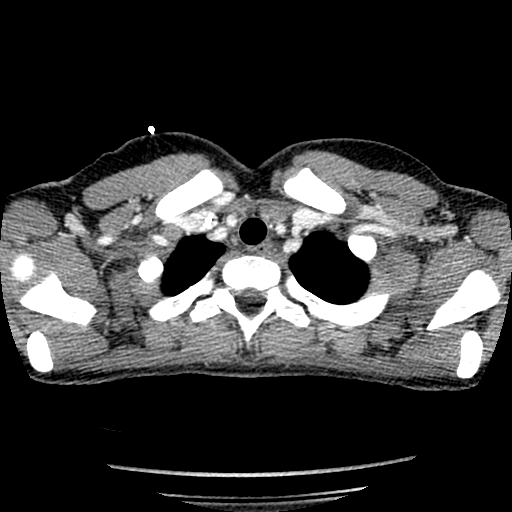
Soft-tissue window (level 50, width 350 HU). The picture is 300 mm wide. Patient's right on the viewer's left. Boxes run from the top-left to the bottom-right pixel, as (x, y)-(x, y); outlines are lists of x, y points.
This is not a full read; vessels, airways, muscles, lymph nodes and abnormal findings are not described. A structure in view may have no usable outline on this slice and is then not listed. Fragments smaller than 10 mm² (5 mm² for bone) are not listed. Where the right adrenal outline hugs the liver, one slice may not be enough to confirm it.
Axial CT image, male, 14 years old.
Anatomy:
Right lung: outline (190, 236) (201, 236) (210, 242) (220, 244) (222, 251) (210, 267) (194, 283) (177, 293) (167, 293) (164, 290) (165, 267) (181, 241). The spinal canal is at outline (246, 289) (257, 290) (265, 297) (264, 305) (257, 311) (247, 312) (243, 310) (237, 303) (237, 296). The esophagus is at (239, 240)-(270, 255). Left lung: outline (320, 232) (328, 234) (345, 246) (365, 267) (367, 274) (365, 286) (352, 301) (334, 303) (323, 299) (302, 285) (290, 267) (290, 259) (302, 248) (304, 241) (309, 236). Bones at outline (23, 257) (30, 260) (32, 267) (31, 273) (22, 277) (16, 274) (14, 267) (16, 265) (16, 260); outline (53, 273) (59, 280) (62, 289) (69, 296) (86, 301) (94, 308) (95, 312) (85, 325) (68, 322) (58, 317) (32, 310) (20, 302) (29, 290) (43, 282) (45, 278); outline (35, 331) (38, 331) (44, 336) (50, 351) (52, 367) (51, 369) (46, 371) (40, 371) (35, 368) (30, 362) (28, 356) (27, 339); outline (153, 256) (156, 257) (162, 263) (162, 270) (150, 282) (146, 282) (140, 277) (138, 269) (142, 262) (147, 261); outline (202, 280) (211, 282) (210, 290) (207, 293) (198, 295) (190, 305) (181, 313) (168, 318) (164, 321) (155, 319) (153, 317) (151, 311) (157, 304) (165, 299) (180, 294); outline (202, 170) (209, 170) (220, 180) (222, 184) (221, 190) (200, 204) (175, 215) (170, 221) (160, 217) (156, 213) (159, 201) (166, 194) (189, 181); outline (244, 256) (262, 257) (277, 265) (279, 279) (274, 286) (288, 301) (301, 307) (309, 320) (305, 326) (296, 326) (284, 319) (277, 314) (276, 308) (260, 322) (249, 339) (246, 338) (238, 318) (219, 306) (218, 313) (204, 320) (192, 320) (190, 313) (197, 303) (210, 298) (218, 289) (226, 289) (229, 292) (236, 309) (248, 320) (252, 320) (264, 310) (271, 286) (265, 289) (247, 286) (238, 290) (224, 281) (222, 271) (225, 265) (230, 260); outline (304, 168) (308, 168) (316, 177) (335, 190) (342, 197) (345, 205) (341, 212) (329, 214) (292, 197) (285, 191) (284, 184) (290, 178) (295, 177); outline (292, 276) (303, 289) (329, 304) (343, 306) (353, 304) (371, 295) (384, 294) (386, 295) (386, 301) (381, 311) (370, 320) (359, 325) (346, 327) (311, 313) (305, 303) (292, 296) (286, 285) (287, 281); outline (352, 236) (369, 236) (375, 242) (375, 253) (368, 260) (365, 260) (356, 255) (350, 249) (348, 245) (348, 240); outline (476, 270) (482, 271) (491, 278) (499, 294) (497, 302) (462, 320) (441, 326) (440, 328) (428, 329) (427, 327) (438, 309) (454, 295) (464, 280); outline (469, 331) (473, 331) (479, 336) (482, 342) (482, 354) (475, 372) (469, 377) (461, 377) (457, 374) (457, 369) (461, 355) (461, 339). The skin surface is at outline (151, 131) (200, 136) (248, 164) (261, 162) (291, 144) (306, 140) (374, 140) (411, 154) (448, 182) (479, 190) (499, 200) (510, 213) (510, 299) (491, 355) (477, 381) (461, 390) (420, 391) (319, 376) (179, 374) (88, 385) (49, 384) (33, 377) (20, 355) (1, 299) (1, 212) (11, 196) (20, 190) (69, 176) (101, 155).